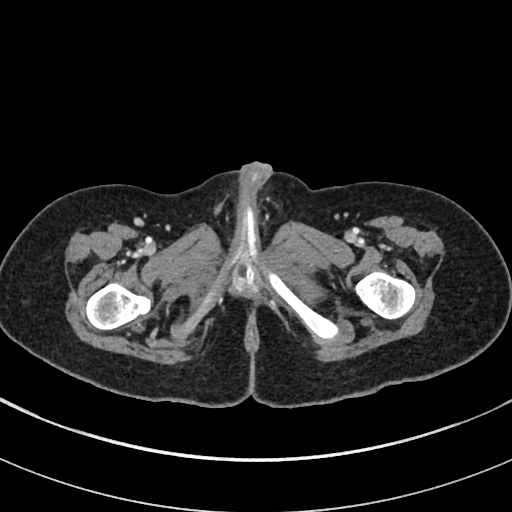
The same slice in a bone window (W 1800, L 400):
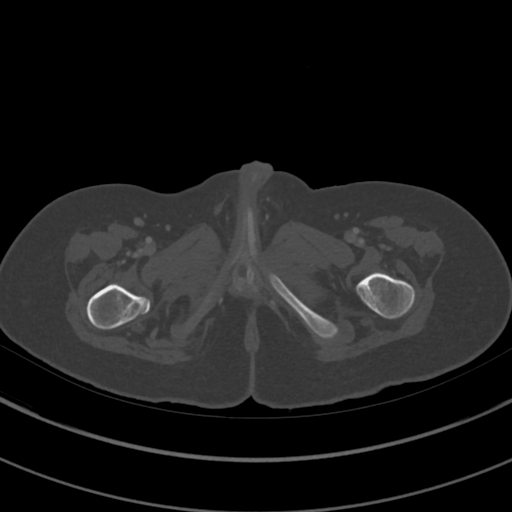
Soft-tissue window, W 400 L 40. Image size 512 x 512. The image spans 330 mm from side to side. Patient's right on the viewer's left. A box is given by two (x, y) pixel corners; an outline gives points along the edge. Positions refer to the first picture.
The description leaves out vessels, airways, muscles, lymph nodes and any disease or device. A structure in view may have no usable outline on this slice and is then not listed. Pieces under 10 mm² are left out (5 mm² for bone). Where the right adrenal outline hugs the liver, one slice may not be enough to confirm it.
Axial CT image, boy, 13 years old, with contrast.
Anatomy:
[{"structure": "right proximal femur", "location": ["(87, 284)-(149, 329)"], "area": "8.1 cm²"},
{"structure": "left proximal femur", "location": ["(355, 273)-(414, 318)"], "area": "7.9 cm²"},
{"structure": "other bones", "location": ["outline (272, 274) (278, 277) (284, 285) (302, 303) (312, 311) (333, 324) (337, 328) (336, 333) (331, 337) (322, 337) (318, 335) (274, 288) (270, 281) (270, 275)"]},
{"structure": "skin surface", "location": ["outline (251, 163) (266, 164) (315, 188) (391, 182) (424, 188) (449, 198) (482, 226) (510, 267) (510, 320) (477, 356) (431, 379) (393, 385) (364, 397) (291, 409) (254, 400) (222, 408) (203, 408) (117, 395) (48, 365) (1, 332) (1, 257) (28, 223) (54, 200) (76, 190) (105, 184) (126, 184) (160, 193) (174, 193)"]}]